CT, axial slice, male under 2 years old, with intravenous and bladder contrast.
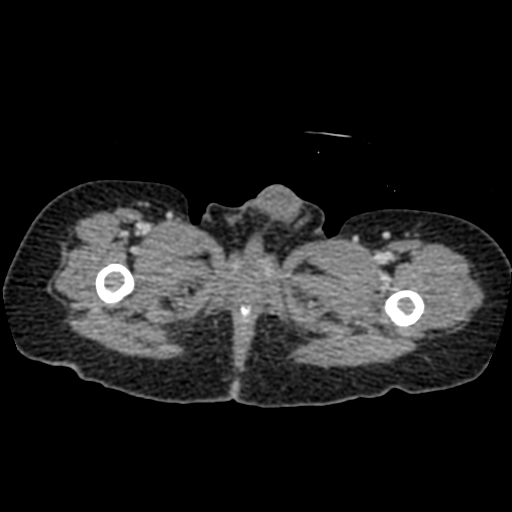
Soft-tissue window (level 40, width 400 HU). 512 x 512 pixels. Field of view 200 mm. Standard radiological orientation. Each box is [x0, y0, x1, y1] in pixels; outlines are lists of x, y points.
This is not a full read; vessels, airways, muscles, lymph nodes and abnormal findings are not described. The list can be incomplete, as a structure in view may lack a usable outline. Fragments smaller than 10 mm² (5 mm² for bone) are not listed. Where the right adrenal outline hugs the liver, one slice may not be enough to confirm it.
Anatomy:
[{"structure": "gonad (testis)", "location": ["[240, 199, 255, 210]"]},
{"structure": "bones", "location": ["[95, 263, 134, 303]", "[385, 290, 424, 326]"]},
{"structure": "skin surface", "location": ["outline 104,180 165,185 196,207 232,205 266,189 287,189 311,203 333,223 386,209 451,215 487,233 510,256 507,299 510,305 483,368 473,378 449,388 427,392 389,392 331,404 284,407 232,402 164,402 128,394 27,355 18,344 1,305 5,301 1,278 41,210 78,185"]}]